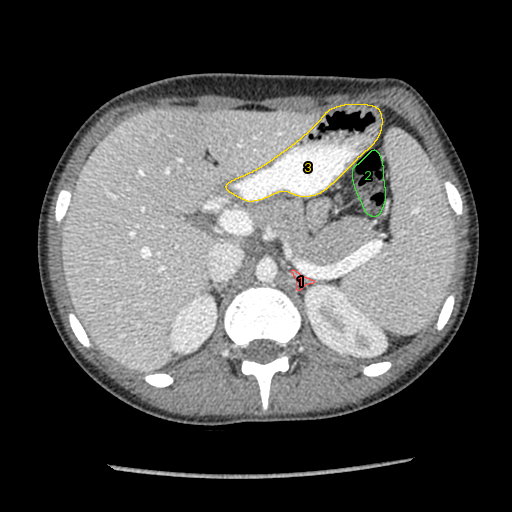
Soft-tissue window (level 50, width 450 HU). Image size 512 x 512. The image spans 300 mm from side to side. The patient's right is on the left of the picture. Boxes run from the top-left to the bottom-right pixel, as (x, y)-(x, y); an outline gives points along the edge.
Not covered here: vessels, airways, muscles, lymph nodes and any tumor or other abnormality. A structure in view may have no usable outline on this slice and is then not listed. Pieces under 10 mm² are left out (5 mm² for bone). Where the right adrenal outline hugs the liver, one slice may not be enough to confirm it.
Transverse CT slice, male aged 14.
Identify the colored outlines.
1: left adrenal gland
2: large intestine
3: stomach
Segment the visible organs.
The spinal canal is at outline (260, 339) (268, 339) (278, 342) (282, 347) (281, 356) (278, 359) (266, 364) (258, 364) (248, 360) (245, 355) (247, 345) (254, 340). Liver at outline (164, 108) (256, 112) (290, 110) (313, 112) (319, 117) (300, 136) (260, 163) (225, 177) (194, 209) (171, 213) (212, 235) (205, 258) (210, 286) (184, 301) (172, 315) (168, 326) (168, 360) (155, 369) (139, 371) (106, 355) (84, 327) (68, 290) (62, 241) (76, 184) (88, 157) (129, 117); 118.9 cm². Gallbladder: outline (192, 212) (214, 214) (217, 216) (217, 223) (216, 225) (212, 226) (212, 230) (210, 231) (180, 216) (180, 214); 1.6 cm². Spleen at outline (394, 127) (410, 134) (429, 158) (449, 210) (454, 238) (453, 270) (445, 296) (431, 321) (412, 334) (386, 330) (360, 311) (340, 286) (348, 273) (375, 258) (392, 242) (394, 195) (384, 139); 44.6 cm². The stomach is at outline (344, 104) (367, 104) (378, 108) (382, 118) (381, 130) (374, 143) (326, 189) (310, 196) (279, 191) (253, 201) (242, 199) (226, 189) (228, 182) (255, 170) (293, 144) (329, 109); 25.7 cm². The pancreas is at outline (279, 194) (288, 194) (301, 200) (305, 226) (311, 236) (315, 236) (328, 224) (347, 216) (364, 218) (374, 234) (347, 256) (335, 262) (318, 265) (307, 261) (292, 250) (273, 226) (268, 225) (260, 231) (256, 229) (249, 212) (242, 207) (243, 204) (262, 202); 15.3 cm². Duodenum at outline (221, 187) (227, 193) (239, 199) (240, 201) (238, 203) (227, 205) (218, 211) (203, 212) (199, 210) (198, 207); 2.0 cm². Small intestine: outline (322, 197) (328, 197) (333, 202) (329, 209) (326, 221) (312, 232) (308, 226) (306, 206) (310, 200); 2.3 cm². Large intestine: outline (374, 149) (379, 153) (382, 160) (385, 201) (380, 213) (376, 216) (371, 216) (365, 212) (354, 188) (352, 168); 5.7 cm². Left adrenal gland at (291, 269)-(314, 290). The right kidney is at outline (207, 292) (211, 294) (215, 304) (215, 327) (212, 333) (193, 351) (185, 355) (178, 355) (172, 346) (172, 322) (177, 312) (184, 304); 7.1 cm². Left kidney: outline (320, 285) (337, 291) (359, 315) (378, 327) (387, 340) (387, 347) (376, 355) (359, 357) (336, 350) (323, 342) (311, 323) (305, 301) (306, 292) (311, 287); 12.2 cm². The bones are at outline (62, 190) (68, 191) (71, 195) (69, 199) (69, 205) (67, 207) (65, 214) (62, 218) (58, 220) (55, 215) (56, 202); outline (70, 314) (74, 315) (81, 324) (86, 333) (90, 345) (85, 346) (76, 337) (70, 325); outline (155, 373) (165, 373) (173, 380) (170, 384) (163, 387) (153, 386) (146, 381) (145, 377) (147, 375); outline (251, 287) (269, 287) (278, 290) (296, 308) (300, 316) (300, 324) (295, 335) (284, 345) (269, 338) (256, 338) (245, 346) (236, 345) (228, 335) (224, 326) (226, 311) (237, 295); outline (281, 357) (285, 357) (287, 359) (288, 368) (284, 372) (279, 370) (272, 375) (270, 381) (269, 395) (267, 399) (267, 406) (266, 408) (264, 408) (262, 404) (258, 380) (253, 374) (244, 374) (241, 370) (241, 366) (244, 361) (254, 361) (256, 363) (266, 364); outline (386, 361) (390, 363) (390, 366) (386, 371) (379, 375) (369, 376) (366, 375) (363, 371) (365, 367) (371, 364); outline (450, 296) (453, 297) (452, 310) (447, 321) (440, 329) (438, 329) (437, 322) (439, 314) (446, 300); outline (446, 182) (449, 182) (457, 190) (459, 194) (462, 202) (462, 208) (460, 213) (457, 213) (449, 203) (445, 187). The skin surface is at outline (198, 73) (392, 78) (418, 92) (439, 120) (461, 161) (473, 194) (479, 233) (477, 268) (467, 310) (453, 338) (436, 360) (399, 392) (359, 411) (326, 419) (189, 425) (154, 417) (120, 400) (89, 376) (64, 345) (44, 299) (37, 250) (40, 211) (54, 169) (78, 129) (107, 101) (150, 82).